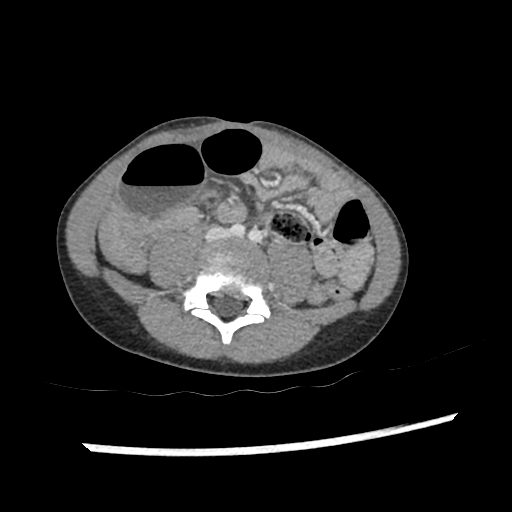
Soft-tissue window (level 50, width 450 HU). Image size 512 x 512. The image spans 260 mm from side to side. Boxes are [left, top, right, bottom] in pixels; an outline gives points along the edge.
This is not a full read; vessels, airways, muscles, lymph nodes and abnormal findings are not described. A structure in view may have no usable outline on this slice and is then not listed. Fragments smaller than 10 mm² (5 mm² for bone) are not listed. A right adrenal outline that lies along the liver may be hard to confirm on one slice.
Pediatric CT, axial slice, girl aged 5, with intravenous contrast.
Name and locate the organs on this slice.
Large intestine: outline 112,197 115,197 119,205 142,226 145,232 149,260 146,269 142,273 134,273 114,265 104,256 100,248 98,234 104,225; outline 280,209 291,210 302,215 306,219 309,226 324,238 320,245 317,247 293,245 286,243 274,236 260,219 260,216 265,212; outline 328,279 336,280 343,287 351,292 351,296 345,300 327,302 322,305 314,305 309,303 306,297 311,285 315,281 322,281; outline 351,198 359,198 363,202 369,216 372,236 368,242 346,246 333,240 330,234 339,208 345,201. Small intestine: outline 224,127 247,128 324,164 338,174 357,196 344,200 331,221 323,225 298,191 261,201 254,189 239,178 210,172 207,174 210,185 221,194 238,196 247,204 246,219 215,225 201,239 178,228 170,229 157,236 149,247 144,226 123,207 116,194 115,185 122,169 142,148 165,142 199,140; outline 327,238 330,238 343,247 353,247 363,244 369,244 373,247 373,263 362,287 358,291 352,291 335,277 323,277 316,270 312,250 320,247. Skeleton: outline 216,272 221,272 224,275 229,274 235,278 239,276 239,279 245,285 258,286 261,289 261,296 270,313 261,322 249,323 236,329 229,343 222,341 220,331 213,324 194,315 191,312 192,308 187,310 184,308 186,298 184,294 196,284 197,278 201,273 213,275 with a hole 233,281 241,287 241,290 252,301 244,316 225,324 207,309 208,305 205,295. The outer skin contour is at outline 188,117 211,118 234,128 257,123 289,128 353,169 389,205 401,226 407,247 405,283 388,321 359,352 341,363 307,373 274,377 218,375 176,367 122,349 96,332 80,315 70,298 58,261 57,229 66,202 97,168 145,132 160,124.